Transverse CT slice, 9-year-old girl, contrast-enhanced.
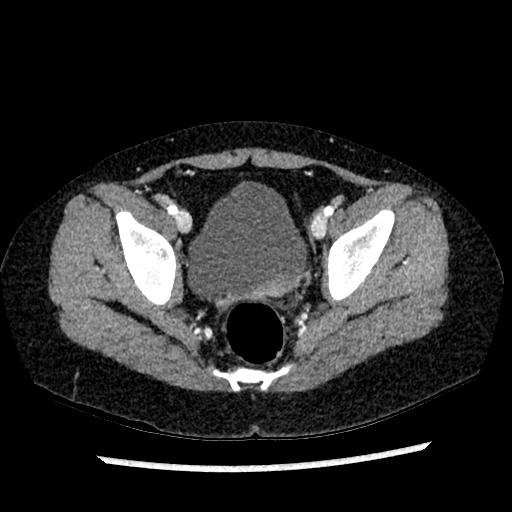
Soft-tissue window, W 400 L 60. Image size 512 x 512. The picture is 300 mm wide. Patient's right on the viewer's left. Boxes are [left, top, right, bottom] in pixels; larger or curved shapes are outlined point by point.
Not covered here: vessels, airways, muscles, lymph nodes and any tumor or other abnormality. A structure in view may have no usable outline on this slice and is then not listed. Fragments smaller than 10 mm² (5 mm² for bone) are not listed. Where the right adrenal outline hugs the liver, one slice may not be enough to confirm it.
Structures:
- Urinary bladder: outline 243,182 263,184 280,195 305,248 307,265 297,276 276,277 235,297 218,302 206,301 192,291 188,282 189,244 200,232 214,204
- Rectum: outline 245,301 267,303 281,317 285,334 284,344 279,356 271,362 259,365 246,363 232,352 226,342 225,323 227,316 233,307
- Uterus and cervix: outline 301,275 301,278 287,292 281,296 273,297 262,294 251,294 253,291 273,280 279,278 298,277
- Bones: outline 121,211 129,212 138,223 162,236 173,250 176,262 174,282 169,299 163,304 150,301 135,284 128,269 116,219 116,215; outline 288,366 288,371 274,378 265,389 261,388 261,385 263,383 262,380 256,382 244,382 238,380 236,383 239,389 234,390 226,378 217,376 213,372 214,370 216,370 221,373 231,374 243,368 249,370 258,370 267,374 277,372 282,368; outline 381,210 390,210 394,215 394,220 377,261 363,281 349,295 338,300 334,299 329,292 327,274 327,258 331,247 340,236 370,220
- Skin surface: outline 235,120 306,126 380,152 434,181 476,220 499,262 501,292 487,349 478,370 468,381 397,415 340,433 301,439 251,437 212,441 166,435 58,397 34,380 24,363 1,298 1,256 22,222 71,180 120,150 184,128